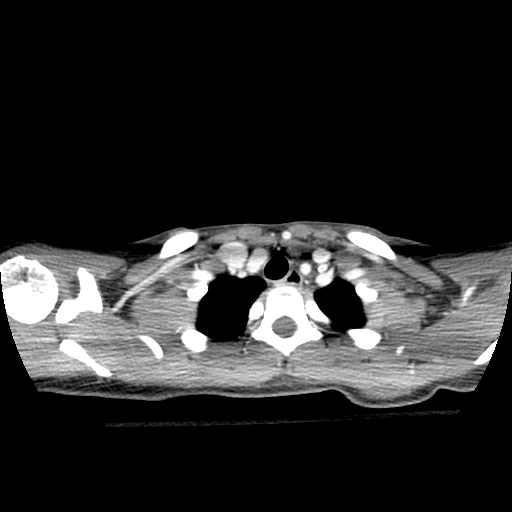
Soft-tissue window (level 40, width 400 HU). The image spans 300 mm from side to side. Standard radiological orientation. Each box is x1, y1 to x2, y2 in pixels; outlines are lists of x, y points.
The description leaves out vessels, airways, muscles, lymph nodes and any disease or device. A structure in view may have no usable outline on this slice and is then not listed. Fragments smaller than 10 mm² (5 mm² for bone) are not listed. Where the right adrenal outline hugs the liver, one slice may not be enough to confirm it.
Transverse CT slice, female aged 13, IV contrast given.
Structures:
- Right lung: outline [222, 276, 231, 276, 237, 280, 254, 277, 261, 279, 264, 283, 264, 287, 247, 308, 245, 323, 241, 332, 229, 339, 213, 337, 201, 331, 198, 327, 202, 301, 210, 286]
- Vertebral canal: outline [282, 316, 288, 316, 295, 322, 295, 330, 293, 334, 286, 338, 282, 338, 277, 335, 272, 328, 273, 323]
- Esophagus: x1=285 y1=268 x2=302 y2=286
- Left lung: outline [337, 280, 348, 284, 353, 289, 359, 302, 360, 311, 363, 316, 363, 322, 356, 327, 350, 327, 347, 325, 339, 326, 336, 321, 321, 309, 316, 300, 316, 293, 319, 290, 327, 287]
- Bone: outline [17, 256, 22, 256, 27, 260, 36, 260, 49, 270, 58, 288, 56, 301, 49, 313, 39, 321, 30, 324, 14, 319, 7, 311, 5, 303, 1, 265]; outline [79, 268, 84, 268, 93, 276, 101, 298, 102, 309, 100, 312, 94, 312, 90, 310, 81, 311, 66, 323, 57, 323, 55, 320, 55, 316, 62, 302, 66, 299, 75, 299, 80, 292, 80, 282, 77, 275]; outline [65, 339, 72, 339, 83, 348, 92, 359, 100, 365, 107, 368, 111, 374, 109, 376, 99, 375, 82, 361, 75, 358, 71, 358, 65, 354, 59, 348, 60, 344]; x1=140 y1=336 x2=162 y2=358; outline [183, 232, 195, 233, 197, 235, 196, 241, 184, 250, 176, 254, 163, 258, 160, 257, 164, 244, 172, 236]; outline [188, 326, 199, 332, 206, 338, 205, 348, 201, 351, 193, 351, 188, 348, 183, 342, 181, 336]; x1=187 y1=285 x2=207 y2=301; outline [277, 284, 295, 288, 304, 303, 309, 299, 312, 300, 327, 319, 327, 321, 317, 320, 307, 313, 308, 320, 313, 327, 316, 327, 321, 336, 316, 340, 301, 343, 287, 355, 267, 342, 252, 336, 264, 315, 251, 319, 250, 310, 257, 301, 260, 301, 265, 309, 268, 292, 275, 288] with a hole [282, 315, 292, 318, 298, 326, 291, 337, 281, 338, 271, 329, 274, 320]; outline [353, 231, 368, 233, 380, 239, 392, 251, 394, 258, 390, 259, 381, 255, 374, 254, 366, 249, 357, 246, 348, 237, 348, 234]; outline [355, 329, 370, 329, 376, 332, 380, 338, 373, 347, 369, 349, 361, 348, 355, 344, 355, 341, 349, 333, 350, 330]; outline [361, 280, 367, 284, 366, 286, 368, 288, 374, 289, 377, 292, 377, 296, 374, 301, 366, 302, 357, 293, 356, 285]; x1=474 y1=343 x2=494 y2=364
- Body surface (skin): outline [291, 221, 364, 224, 387, 234, 443, 248, 510, 244, 511, 277, 505, 312, 495, 346, 476, 385, 462, 393, 442, 390, 425, 401, 394, 411, 370, 411, 333, 390, 275, 397, 197, 394, 165, 401, 139, 401, 46, 393, 35, 385, 4, 313, 0, 281, 1, 244, 53, 240, 112, 246, 183, 226, 197, 229, 215, 224]